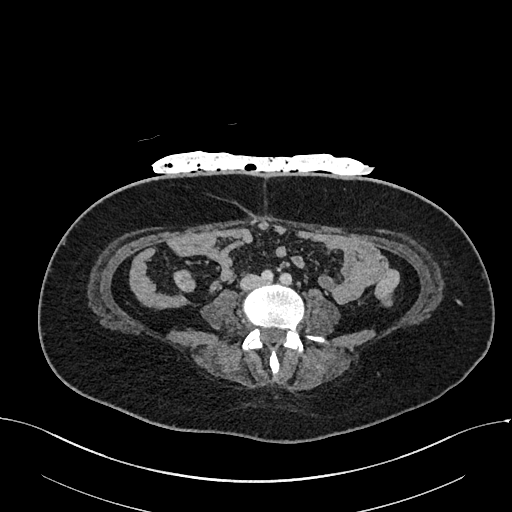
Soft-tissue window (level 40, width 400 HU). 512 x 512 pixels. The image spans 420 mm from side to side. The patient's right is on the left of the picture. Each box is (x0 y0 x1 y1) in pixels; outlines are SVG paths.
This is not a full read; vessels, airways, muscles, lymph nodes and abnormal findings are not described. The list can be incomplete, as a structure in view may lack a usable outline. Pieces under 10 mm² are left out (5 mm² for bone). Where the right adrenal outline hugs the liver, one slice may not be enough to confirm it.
Transverse CT slice, boy, 15 years old, contrast given.
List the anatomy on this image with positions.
The small bowel is at outline M149 247L154 248V252L147 261L145 267V274L156 289L160 293L166 295L154 300L151 306L147 307L138 300L132 291L129 283V273L132 260L141 251Z; outline M231 228H246L252 235L251 241L244 242L228 253L233 261L231 267L235 276V279L231 283L224 281L220 277L222 268L220 264L211 257L206 255L179 256L167 243V240L173 238Z with a hole M219 236L241 237L225 249L218 251L215 248L214 243Z; outline M179 269H186L194 276L195 287L192 291H184L176 284L173 275L174 272Z; (257 221 269 231); (275 225 285 233); (276 245 286 256); (291 256 305 268); outline M299 230L363 239L374 245L384 255L388 266L375 281L363 288L357 299L340 304L329 290L318 283V278L325 275L336 284L344 281L341 270L345 262L344 251L335 247L328 253L325 243L302 238L296 233Z. Large bowel at outline M178 295L183 296L188 302H196L199 304L193 306L190 303H185L180 306L166 307L162 309H157L153 306V304L159 300Z; (209 281 219 292); outline M389 269H395L398 271L400 275V281L392 294L393 304L390 307L386 308L375 296L374 288L384 273Z. Bone at outline M255 329L259 331V340L261 342V347L244 349L242 346L244 340L250 332Z; outline M267 285H279L289 288L300 298L303 313L294 330L302 345L300 351L297 348L294 349L284 345L286 335L291 330L288 327L257 325L250 320L244 310V303L249 294L257 288Z; (270 352 279 372); (308 336 323 341). Body surface (skin) at outline M197 149L263 156L320 152L349 156L375 167L366 177L368 179L400 186L436 204L463 229L489 279L495 318L491 341L481 360L456 385L418 409L366 429L310 443H271L223 433L167 429L71 389L52 370L38 334L40 291L56 247L74 221L92 204L123 186L157 176L150 166L155 160L171 153Z.